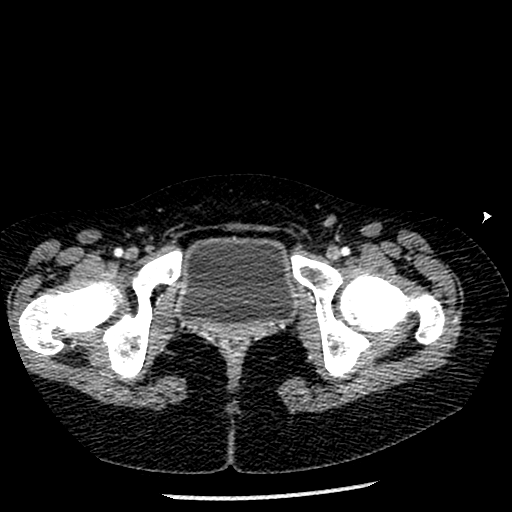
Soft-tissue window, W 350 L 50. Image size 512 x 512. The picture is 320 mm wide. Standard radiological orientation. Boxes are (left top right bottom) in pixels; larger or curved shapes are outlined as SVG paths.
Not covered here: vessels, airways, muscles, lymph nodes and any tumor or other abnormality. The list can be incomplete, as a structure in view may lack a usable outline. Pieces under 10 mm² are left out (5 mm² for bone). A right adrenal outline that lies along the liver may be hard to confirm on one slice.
Pediatric CT, axial slice, 12 y, female, IV and oral contrast given.
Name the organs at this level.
Urinary bladder, rectum, right proximal femur and left proximal femur.
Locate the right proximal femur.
Outline M101 279H110L122 288L125 302L120 308L100 324L85 331L71 332L60 327L53 328L50 332L51 337L64 344L54 354L39 353L27 346L20 331L19 318L29 303L40 296L68 292Z; 17.9 cm².
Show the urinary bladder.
Outline M213 237L273 238L280 241L289 260L297 302L296 315L277 325L239 331L211 329L179 318L176 303L186 248L196 240Z; 38.4 cm².
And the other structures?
- Rectum: outline M228 337L248 338L249 342L246 349L236 356L230 355L222 347V340Z; 1.7 cm²
- Left proximal femur: outline M365 276L384 280L409 296L421 292L430 294L444 316L439 336L426 344L416 339V331L421 321L420 313L416 309L380 331H364L351 326L343 316L340 297L349 283Z; 16.5 cm²
- Other bones: outline M172 251L181 253L180 274L171 284L160 282L151 289L149 302L152 318L144 360L134 376L124 377L111 367L108 347L103 337L126 314L133 318L137 314L139 304L133 281L141 269L148 262Z; outline M294 255L325 263L338 272L342 282L331 298L333 316L370 344L360 352L352 370L341 376L331 374L325 367L316 315V297L312 289L303 285L294 276L291 262Z
- Skin surface: outline M238 173L279 176L352 202L430 214L460 229L483 250L505 281L509 298L489 359L475 386L453 414L401 443L360 459L321 469L267 476L236 471L174 475L121 467L95 454L64 424L33 381L10 327L1 297V231L24 218L45 212L114 208L183 180Z